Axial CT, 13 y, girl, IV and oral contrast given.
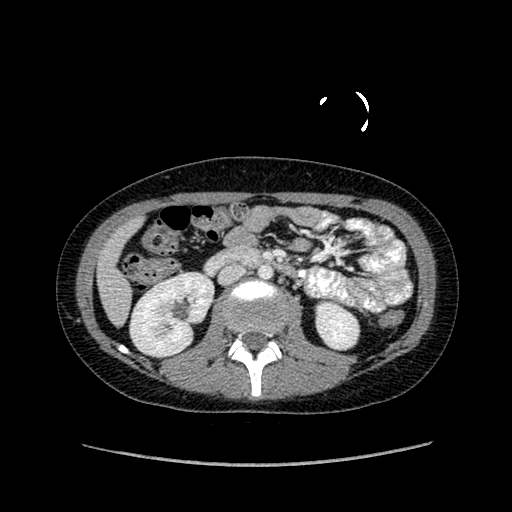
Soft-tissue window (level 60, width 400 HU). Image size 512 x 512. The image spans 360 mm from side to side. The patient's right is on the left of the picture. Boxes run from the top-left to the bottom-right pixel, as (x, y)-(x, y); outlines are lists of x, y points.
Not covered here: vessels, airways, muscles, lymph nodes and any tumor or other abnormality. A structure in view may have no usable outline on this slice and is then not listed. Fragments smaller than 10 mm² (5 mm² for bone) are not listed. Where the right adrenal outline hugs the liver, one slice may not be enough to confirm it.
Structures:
Liver: outline (139, 215) (144, 216) (144, 219) (139, 228) (125, 242) (115, 263) (116, 267) (127, 279) (131, 290) (127, 316) (125, 321) (117, 327) (109, 319) (102, 304) (97, 284) (97, 262) (109, 238) (119, 228). Duodenum: outline (242, 247) (251, 247) (258, 250) (263, 258) (262, 263) (258, 266) (252, 267) (239, 262) (230, 262) (222, 265) (218, 271) (212, 276) (209, 276) (204, 272) (203, 267) (205, 262) (214, 254) (228, 248); outline (269, 261) (285, 264) (291, 267) (293, 269) (294, 274) (288, 275) (279, 271) (271, 266) (268, 263). Small intestine: outline (259, 205) (276, 207) (309, 206) (332, 212) (339, 217) (339, 220) (336, 223) (332, 223) (323, 231) (315, 232) (306, 226) (294, 222) (287, 215) (279, 214) (275, 215) (269, 223) (258, 232) (258, 242) (256, 244) (225, 245) (223, 243) (224, 236) (241, 224) (253, 207); (288, 239)-(310, 252); outline (351, 218) (364, 218) (384, 224) (404, 243) (405, 266) (413, 287) (412, 295) (407, 300) (373, 313) (333, 299) (306, 295) (298, 272) (309, 266) (331, 268) (346, 277) (369, 278) (372, 275) (358, 263) (358, 259) (368, 253) (371, 247) (363, 242) (358, 232) (348, 231) (344, 226) (345, 221). Large intestine: outline (236, 201) (247, 204) (247, 212) (241, 220) (228, 226) (216, 241) (208, 240) (202, 230) (191, 226) (182, 233) (175, 253) (181, 264) (179, 271) (141, 288) (124, 274) (121, 266) (124, 257) (131, 252) (143, 253) (141, 236) (163, 207) (193, 204) (226, 206); (377, 308)-(404, 329). Right kidney: outline (192, 271) (211, 280) (213, 296) (203, 319) (191, 325) (191, 342) (183, 350) (165, 357) (154, 357) (141, 352) (130, 337) (130, 318) (134, 306) (156, 284). Left kidney: (315, 301)-(359, 350). Bones: (119, 345)-(127, 352); outline (237, 339) (242, 343) (241, 344) (244, 349) (252, 356) (253, 360) (256, 360) (259, 353) (268, 347) (268, 344) (272, 341) (276, 344) (281, 354) (279, 357) (277, 356) (274, 360) (268, 362) (262, 368) (260, 394) (258, 396) (252, 395) (251, 393) (252, 388) (249, 372) (245, 364) (241, 361) (233, 359) (229, 354) (230, 348); (232, 280)-(273, 299). Skin surface at outline (226, 156) (294, 158) (367, 172) (402, 187) (435, 216) (453, 250) (459, 295) (447, 344) (433, 367) (417, 384) (387, 401) (334, 413) (192, 413) (127, 397) (107, 385) (85, 365) (64, 333) (56, 303) (58, 263) (75, 226) (99, 202) (137, 180) (175, 166).